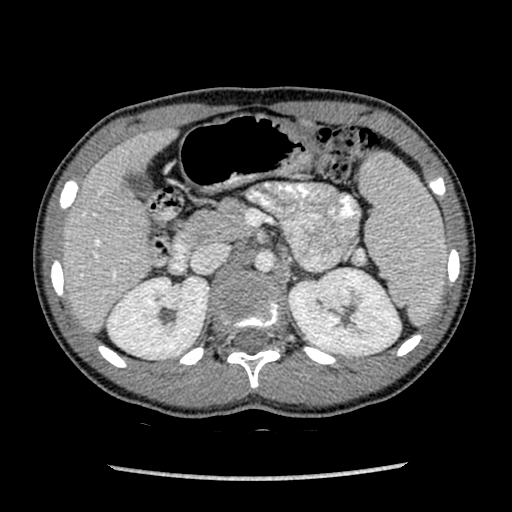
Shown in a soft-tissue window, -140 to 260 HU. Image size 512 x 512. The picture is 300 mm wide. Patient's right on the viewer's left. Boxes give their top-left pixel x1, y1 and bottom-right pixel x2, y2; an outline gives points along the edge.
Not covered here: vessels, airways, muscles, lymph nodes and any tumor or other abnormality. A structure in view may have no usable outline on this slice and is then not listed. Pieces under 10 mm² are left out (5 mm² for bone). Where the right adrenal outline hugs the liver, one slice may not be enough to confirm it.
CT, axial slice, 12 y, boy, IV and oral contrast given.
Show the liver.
Outline [163, 128, 174, 128, 179, 133, 151, 157, 144, 171, 128, 170, 119, 183, 145, 210, 150, 271, 118, 299, 105, 318, 102, 331, 90, 333, 78, 322, 66, 291, 62, 257, 64, 223, 84, 179, 101, 158, 131, 138].
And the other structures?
Right kidney: outline [192, 275, 206, 280, 208, 301, 199, 335, 180, 356, 165, 360, 145, 359, 124, 351, 111, 339, 106, 320, 130, 289, 157, 277, 169, 277, 176, 285]
Gallbladder: x1=121 y1=171 x2=153 y2=199
Large intestine: outline [166, 186, 175, 187, 182, 193, 184, 205, 183, 209, 166, 224, 170, 240, 168, 261, 164, 267, 157, 268, 152, 265, 149, 219, 144, 203, 156, 190]; outline [320, 125, 333, 128, 343, 125, 367, 127, 381, 139, 378, 145, 369, 153, 361, 156, 356, 155, 353, 159, 350, 176, 345, 181, 336, 183, 320, 173, 315, 173, 317, 160, 311, 137]
Duodenum: outline [202, 208, 206, 208, 207, 210, 199, 218, 195, 227, 196, 243, 189, 256, 187, 272, 182, 275, 171, 274, 168, 272, 168, 265, 171, 254, 172, 239, 184, 222, 191, 215]
Stomach: outline [239, 112, 260, 112, 289, 120, 314, 121, 317, 125, 309, 138, 315, 155, 314, 167, 304, 174, 259, 179, 211, 195, 201, 196, 194, 192, 179, 168, 178, 149, 182, 138, 194, 126, 219, 122]
Pancreas: x1=197 y1=196 x2=256 y2=244
Spinal canal: x1=237 y1=327 x2=266 y2=352
Small intestine: outline [264, 181, 324, 181, 347, 192, 362, 210, 357, 242, 367, 254, 367, 264, 358, 267, 350, 259, 345, 259, 323, 272, 303, 270, 290, 250, 281, 224, 243, 196, 248, 187]
Left kidney: outline [340, 267, 354, 267, 369, 274, 383, 288, 397, 311, 401, 331, 387, 348, 363, 356, 343, 356, 317, 346, 298, 326, 288, 303, 290, 290, 301, 281, 316, 281]
Spleen: outline [378, 149, 396, 155, 418, 176, 441, 216, 447, 245, 443, 292, 431, 319, 416, 327, 408, 318, 408, 306, 405, 304, 399, 308, 392, 301, 388, 283, 370, 257, 364, 241, 365, 223, 373, 205, 359, 193, 357, 176, 365, 158]
Skeleton: x1=51 y1=261 x2=63 y2=295; x1=60 y1=181 x2=78 y2=208; outline [100, 346, 106, 347, 114, 352, 124, 361, 125, 366, 118, 367, 108, 361, 100, 353, 98, 348]; x1=180 y1=347 x2=203 y2=364; x1=221 y1=279 x2=279 y2=328; outline [269, 349, 277, 350, 279, 357, 273, 361, 266, 362, 260, 368, 257, 376, 258, 384, 255, 387, 251, 386, 248, 373, 241, 364, 230, 363, 227, 360, 229, 355, 233, 352, 243, 352, 250, 356, 253, 356, 261, 351, 266, 351]; outline [306, 347, 318, 349, 330, 355, 335, 360, 330, 364, 318, 363, 306, 353, 304, 349]; x1=397 y1=335 x2=421 y2=355; x1=430 y1=178 x2=445 y2=195; x1=447 y1=250 x2=459 y2=281
Outer skin contour: outline [219, 86, 304, 86, 345, 90, 379, 98, 405, 113, 433, 141, 453, 168, 467, 200, 475, 237, 475, 269, 469, 298, 452, 337, 441, 353, 416, 380, 396, 395, 333, 417, 288, 417, 247, 410, 204, 419, 182, 419, 110, 395, 70, 360, 53, 336, 36, 292, 32, 250, 40, 202, 57, 166, 91, 127, 120, 108, 178, 92]